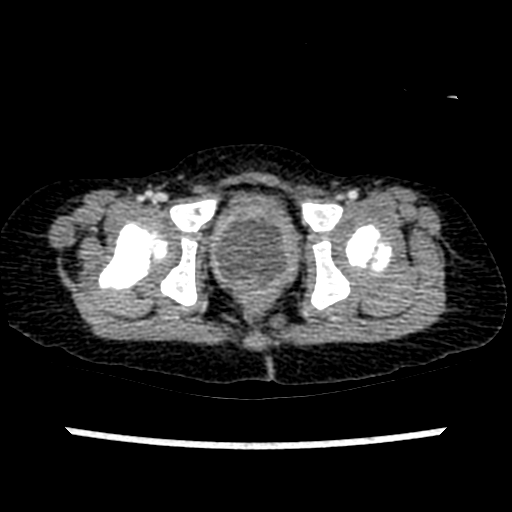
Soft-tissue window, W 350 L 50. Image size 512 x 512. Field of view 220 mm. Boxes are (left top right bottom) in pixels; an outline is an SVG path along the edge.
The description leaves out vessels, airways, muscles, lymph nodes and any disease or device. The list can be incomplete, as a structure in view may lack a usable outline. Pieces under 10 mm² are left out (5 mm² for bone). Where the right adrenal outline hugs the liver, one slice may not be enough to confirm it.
Transverse CT slice, 2-year-old male, with intravenous and oral contrast.
Outlined structures:
Bladder: (229 196 279 206)
Rectum: outline M245 292L278 293L277 297L264 312L261 321L257 326H254L249 323L244 317V311L240 303L239 295Z
Prostate gland: outline M250 206L279 208L289 215L296 238V270L292 280L282 287L231 292L222 286L214 270L212 237L223 212Z
Head of the right femur: outline M128 223L161 232L168 242L167 251L163 257L149 264L148 273L143 279L128 287L102 286L98 282L100 273L113 255L122 226Z
Head of the left femur: outline M368 224L373 226L379 232L380 240L382 242L390 244L393 248L389 263L382 271L379 272L363 266L355 265L348 261L346 257L345 247L352 233L356 229Z
Remaining bones: outline M182 238H187L191 241H194L197 245L195 248L194 267L196 300L193 304L187 306L168 295H165L161 290L162 281L181 261L183 251L181 244Z; outline M203 200L215 201L213 214L196 231H183L176 225L171 218L170 210L174 206L199 202Z; outline M305 203L337 205L342 209L341 215L331 229L324 231H315L304 218L302 205Z; outline M324 240L328 241L330 244V257L333 264L349 282V293L343 299L338 300L322 309H318L311 302L317 275L316 260L314 249L312 247Z
Body surface (skin): outline M248 143L288 148L330 172L403 178L433 186L454 198L487 243L508 289L507 308L495 334L475 349L379 377L323 385L287 386L264 382L211 384L95 364L41 345L14 326L1 303V222L28 195L61 180L142 175L166 168L200 150Z